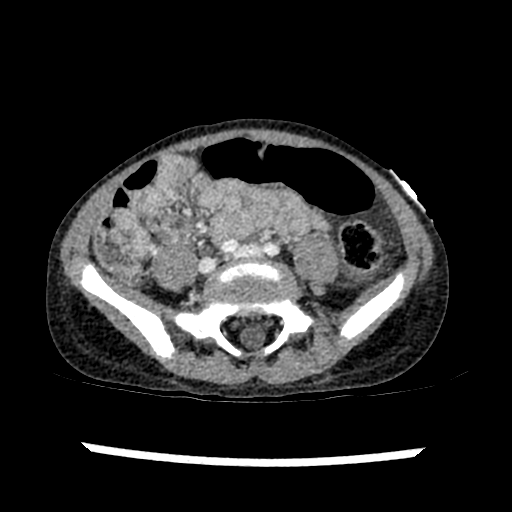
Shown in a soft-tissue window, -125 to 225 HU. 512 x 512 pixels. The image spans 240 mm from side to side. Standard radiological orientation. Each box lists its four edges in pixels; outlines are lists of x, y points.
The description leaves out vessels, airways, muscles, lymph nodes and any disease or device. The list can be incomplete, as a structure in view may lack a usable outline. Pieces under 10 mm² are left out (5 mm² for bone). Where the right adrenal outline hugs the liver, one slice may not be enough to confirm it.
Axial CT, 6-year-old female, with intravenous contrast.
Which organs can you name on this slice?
Large bowel and small bowel.
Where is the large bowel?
Outline (104, 213) (111, 216) (121, 229) (129, 242) (132, 252) (141, 263) (147, 277) (147, 282) (143, 285) (137, 287) (125, 285) (102, 267) (96, 259) (92, 249) (92, 228) (95, 220); outline (240, 135) (296, 147) (326, 147) (340, 153) (360, 167) (375, 184) (377, 198) (374, 206) (361, 215) (336, 217) (308, 204) (286, 187) (255, 186) (231, 177) (212, 179) (202, 165) (200, 150); outline (356, 219) (362, 219) (368, 222) (379, 233) (384, 246) (383, 266) (375, 275) (367, 279) (358, 279) (346, 270) (339, 249) (338, 230) (340, 226) (344, 222).
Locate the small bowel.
Outline (171, 152) (193, 156) (213, 182) (232, 179) (252, 187) (288, 189) (320, 212) (332, 230) (309, 232) (285, 242) (272, 226) (268, 226) (241, 240) (228, 238) (220, 245) (213, 245) (209, 238) (210, 211) (174, 202) (169, 206) (173, 210) (194, 221) (195, 236) (190, 242) (160, 244) (145, 265) (109, 212) (110, 197) (117, 184) (138, 164) (152, 156).
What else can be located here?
Bone: outline (89, 265) (94, 268) (104, 282) (118, 295) (151, 312) (160, 320) (173, 348) (168, 356) (164, 357) (159, 355) (125, 314) (104, 299) (88, 291) (83, 286) (82, 274) (84, 269); outline (213, 304) (230, 304) (236, 306) (237, 308) (234, 312) (227, 315) (219, 324) (219, 329) (222, 335) (237, 350) (237, 354) (231, 353) (225, 349) (213, 337) (195, 336) (179, 325) (176, 321) (177, 316) (180, 314) (197, 315); outline (242, 264) (259, 264) (269, 266) (277, 272) (277, 276) (275, 278) (271, 278) (250, 273) (243, 273) (227, 280) (223, 280) (221, 278) (222, 274) (225, 271); outline (285, 300) (289, 301) (303, 314) (307, 316) (310, 320) (310, 323) (305, 330) (289, 334) (278, 347) (272, 351) (267, 351) (267, 348) (276, 340) (282, 331) (284, 321) (279, 315) (266, 311) (263, 308) (263, 306) (265, 304) (281, 302); outline (398, 276) (401, 276) (403, 284) (397, 298) (391, 305) (357, 334) (352, 337) (345, 336) (342, 333) (342, 329) (346, 322) (361, 307) (383, 291)
Body surface (skin): outline (243, 119) (296, 122) (333, 137) (383, 167) (417, 209) (431, 219) (442, 242) (448, 269) (446, 309) (431, 345) (409, 369) (378, 385) (244, 401) (121, 385) (79, 372) (56, 347) (46, 314) (48, 257) (62, 220) (95, 183) (166, 136) (194, 126)